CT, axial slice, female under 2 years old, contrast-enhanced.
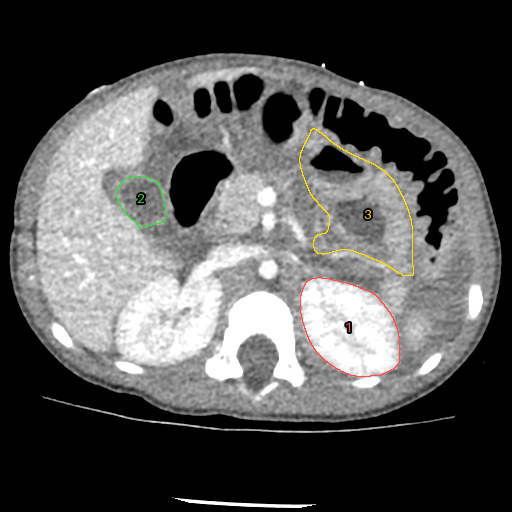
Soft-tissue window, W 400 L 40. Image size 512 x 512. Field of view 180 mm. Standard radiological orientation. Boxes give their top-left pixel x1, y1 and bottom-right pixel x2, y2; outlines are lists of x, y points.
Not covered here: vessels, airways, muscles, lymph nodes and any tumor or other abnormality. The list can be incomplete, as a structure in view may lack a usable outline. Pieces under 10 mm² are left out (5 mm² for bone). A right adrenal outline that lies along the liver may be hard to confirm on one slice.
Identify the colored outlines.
1: left kidney
2: gallbladder
3: small intestine
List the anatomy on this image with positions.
| Organ or tissue | Where |
|---|---|
| Spinal canal | x1=243 y1=340 x2=272 y2=371 |
| Liver | outline [152, 85, 157, 88, 157, 94, 149, 109, 150, 137, 143, 168, 139, 173, 122, 178, 115, 187, 114, 196, 121, 211, 148, 241, 161, 252, 178, 254, 182, 265, 176, 274, 149, 279, 131, 293, 115, 319, 109, 350, 97, 352, 78, 342, 65, 330, 44, 295, 36, 261, 38, 207, 56, 154, 77, 125, 101, 105]; x1=186 y1=66 x2=261 y2=88; about 27.8 cm² on this slice |
| Gallbladder | outline [131, 176, 148, 177, 158, 183, 163, 194, 165, 206, 166, 218, 164, 221, 145, 227, 139, 227, 123, 211, 116, 197, 116, 191, 118, 185, 124, 179]; about 2.5 cm² on this slice |
| Spleen | outline [416, 306, 423, 306, 430, 311, 432, 316, 432, 327, 426, 343, 420, 349, 413, 352, 410, 351, 404, 345, 403, 333, 405, 315, 410, 309]; about 1.4 cm² on this slice |
| Stomach | outline [276, 88, 286, 88, 296, 92, 301, 98, 306, 116, 306, 128, 303, 138, 297, 143, 286, 147, 276, 147, 268, 142, 258, 125, 260, 104, 264, 97]; about 2.9 cm² on this slice |
| Pancreas | outline [245, 174, 252, 174, 259, 177, 264, 184, 264, 187, 255, 197, 258, 208, 258, 218, 252, 229, 243, 233, 228, 234, 221, 227, 218, 218, 220, 198, 229, 181]; outline [392, 275, 402, 276, 406, 279, 408, 283, 407, 297, 403, 309, 400, 313, 396, 313, 386, 303, 379, 290, 380, 280, 386, 276]; about 3.7 cm² on this slice |
| Duodenum | outline [199, 147, 228, 148, 233, 153, 239, 169, 224, 182, 200, 224, 182, 233, 174, 228, 168, 215, 166, 182, 177, 158, 184, 152]; x1=314 y1=211 x2=327 y2=232; about 5.5 cm² on this slice |
| Small intestine | outline [312, 128, 344, 150, 375, 164, 393, 179, 411, 219, 412, 275, 402, 275, 352, 250, 323, 254, 314, 250, 314, 237, 327, 230, 329, 216, 310, 194, 300, 168, 300, 152]; about 12.4 cm² on this slice |
| Large intestine | outline [245, 73, 260, 74, 268, 84, 255, 109, 233, 115, 221, 115, 205, 123, 188, 122, 165, 133, 157, 133, 151, 109, 160, 95, 179, 96, 199, 86, 222, 79, 234, 79]; outline [311, 84, 349, 96, 399, 124, 422, 132, 448, 154, 457, 179, 459, 217, 449, 261, 433, 283, 424, 284, 416, 273, 414, 225, 399, 185, 384, 168, 342, 147, 314, 123, 304, 99, 304, 92]; about 19.2 cm² on this slice |
| Right kidney | outline [170, 276, 177, 278, 182, 286, 207, 276, 214, 276, 220, 281, 221, 298, 213, 336, 199, 353, 172, 365, 149, 366, 130, 361, 119, 353, 115, 344, 120, 313, 141, 287, 157, 278]; about 9.4 cm² on this slice |
| Left kidney | outline [316, 277, 353, 284, 380, 299, 393, 317, 399, 336, 399, 362, 393, 369, 380, 375, 350, 375, 330, 365, 315, 351, 302, 322, 300, 295, 305, 282]; about 9.4 cm² on this slice |
| Skeleton | x1=52 y1=323 x2=72 y2=347; x1=116 y1=361 x2=142 y2=373; outline [255, 292, 272, 294, 289, 309, 292, 316, 295, 357, 304, 378, 298, 386, 273, 374, 279, 354, 274, 342, 263, 333, 254, 333, 239, 345, 236, 352, 242, 368, 239, 377, 220, 380, 211, 377, 205, 370, 207, 360, 219, 351, 216, 347, 222, 344, 224, 332, 228, 327, 227, 313, 236, 301]; x1=261 y1=383 x2=277 y2=395; x1=352 y1=376 x2=379 y2=387; x1=419 y1=353 x2=441 y2=374; x1=468 y1=285 x2=482 y2=318 |
| Outer skin contour | outline [211, 53, 269, 55, 301, 60, 353, 82, 394, 94, 442, 123, 472, 157, 489, 196, 498, 231, 501, 262, 497, 294, 487, 325, 474, 349, 449, 377, 424, 396, 390, 413, 343, 423, 268, 423, 177, 415, 79, 377, 49, 352, 28, 324, 11, 282, 9, 246, 18, 183, 37, 144, 57, 120, 96, 88, 157, 64] |